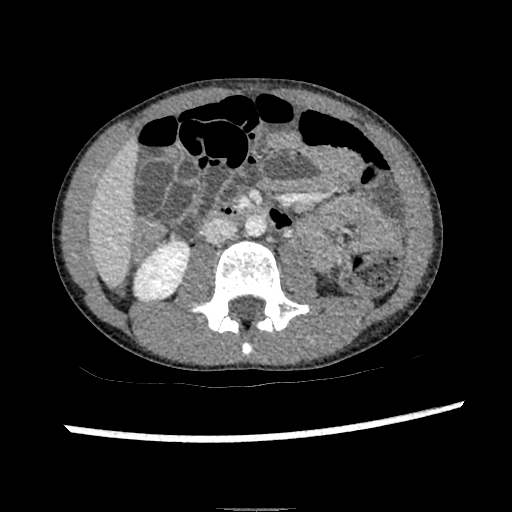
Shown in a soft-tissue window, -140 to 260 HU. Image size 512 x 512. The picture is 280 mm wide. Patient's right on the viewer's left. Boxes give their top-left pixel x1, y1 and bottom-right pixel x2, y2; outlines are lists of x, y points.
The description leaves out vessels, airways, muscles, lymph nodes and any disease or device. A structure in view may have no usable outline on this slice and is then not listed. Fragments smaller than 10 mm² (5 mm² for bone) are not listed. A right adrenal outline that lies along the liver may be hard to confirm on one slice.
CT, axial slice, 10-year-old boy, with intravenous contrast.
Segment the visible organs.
| Label | Position |
|---|---|
| Liver | outline [132, 136, 135, 137, 137, 153, 133, 180, 130, 256, 122, 281, 112, 288, 102, 278, 96, 266, 88, 221, 93, 197, 104, 171] |
| Large intestine | x1=116 y1=270 x2=129 y2=297; outline [136, 214, 147, 220, 163, 225, 168, 230, 168, 233, 165, 240, 162, 243, 155, 247, 136, 266, 133, 267, 131, 265, 131, 257]; x1=338 y1=249 x2=402 y2=298 |
| Right kidney | x1=133 y1=241 x2=189 y2=300 |
| Small intestine | outline [244, 93, 272, 93, 335, 114, 359, 127, 385, 156, 399, 184, 404, 206, 403, 251, 393, 246, 379, 247, 363, 252, 353, 251, 344, 260, 347, 242, 360, 231, 356, 225, 345, 223, 334, 229, 325, 229, 336, 247, 338, 268, 321, 273, 309, 267, 296, 244, 294, 230, 297, 222, 290, 214, 290, 208, 294, 203, 320, 204, 342, 195, 357, 196, 360, 187, 350, 181, 331, 189, 305, 191, 263, 191, 239, 184, 234, 199, 215, 207, 215, 214, 204, 223, 203, 238, 198, 241, 171, 239, 164, 223, 138, 213, 135, 180, 139, 155, 137, 136, 141, 127, 184, 108, 225, 95] |
| Duodenum | outline [219, 205, 227, 205, 235, 210, 243, 210, 257, 205, 273, 206, 281, 209, 288, 214, 294, 221, 295, 225, 293, 227, 286, 226, 280, 230, 272, 231, 269, 228, 268, 222, 264, 216, 260, 214, 250, 214, 244, 219, 243, 226, 239, 227, 236, 221, 218, 216, 217, 207] |
| Spinal canal | x1=228 y1=295 x2=264 y2=318 |
| Left kidney | x1=327 y1=274 x2=333 y2=282 |
| Bones | outline [244, 241, 260, 244, 271, 252, 279, 272, 283, 294, 290, 301, 308, 307, 308, 311, 292, 317, 280, 330, 262, 330, 257, 326, 267, 317, 264, 313, 266, 301, 258, 295, 242, 294, 228, 301, 227, 315, 238, 324, 237, 332, 213, 330, 208, 325, 206, 315, 193, 310, 212, 299, 215, 271, 223, 252]; x1=242 y1=343 x2=251 y2=353 |
| Skin surface | outline [242, 78, 308, 82, 339, 92, 371, 109, 395, 128, 414, 150, 439, 202, 443, 234, 441, 256, 433, 282, 422, 302, 385, 339, 323, 368, 297, 372, 189, 371, 144, 359, 109, 339, 83, 315, 64, 287, 54, 259, 52, 222, 60, 187, 79, 151, 104, 124, 171, 88, 209, 79] |